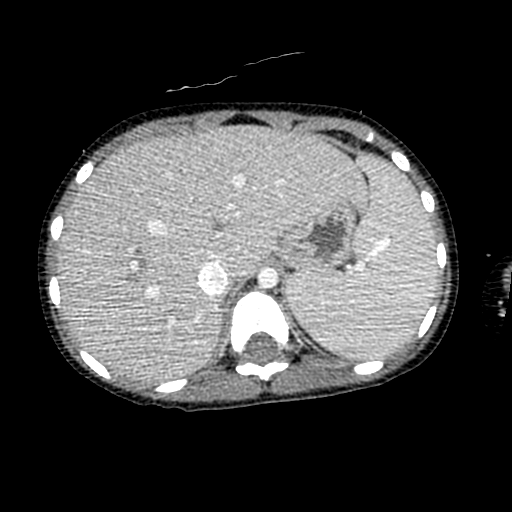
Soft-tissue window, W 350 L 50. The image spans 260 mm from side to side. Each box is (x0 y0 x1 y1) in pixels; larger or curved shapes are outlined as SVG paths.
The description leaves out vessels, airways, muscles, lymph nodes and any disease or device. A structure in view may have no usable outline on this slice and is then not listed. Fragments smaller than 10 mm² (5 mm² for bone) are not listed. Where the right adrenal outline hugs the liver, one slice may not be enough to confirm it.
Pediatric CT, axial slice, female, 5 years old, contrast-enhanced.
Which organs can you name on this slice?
Liver, spinal canal, stomach and spleen.
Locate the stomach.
Outline M343 205L350 206L357 211L353 243L349 257L344 264L324 269L304 268L289 265L280 257L279 246L284 237L328 210Z.
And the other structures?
Liver: outline M224 126L299 132L338 149L362 174L366 205L351 202L332 205L282 234L274 242L270 255L239 277L229 289L217 349L201 369L188 376L158 380L124 377L89 352L66 318L60 296L59 260L68 220L86 183L118 150L147 140Z
Spinal canal: (246 336 275 363)
Spleen: outline M362 153L376 154L389 160L411 182L431 223L437 261L435 292L414 335L396 354L372 360L345 358L314 341L297 322L284 293V281L292 272H332L352 262L358 228L371 199L370 181L356 161Z
Bones: (49 278 60 304); (50 216 63 239); (76 163 92 182); (81 351 109 378); (157 379 185 392); (231 291 288 351); outline M273 362L286 363L287 366L280 371H276L270 374L267 379H263L257 374L244 375L236 370L237 366L244 365L247 363H252L263 367L266 364Z; (355 361 381 374); (392 152 409 170); (418 306 435 336); (421 191 434 211); (436 243 446 267)
Skin surface: outline M188 102H307L348 108L384 126L421 161L437 183L449 209L459 262V287L453 314L441 340L426 359L390 381L339 395L235 409L184 411L123 399L81 375L64 358L46 324L38 290V242L50 201L78 157L109 128L140 112Z